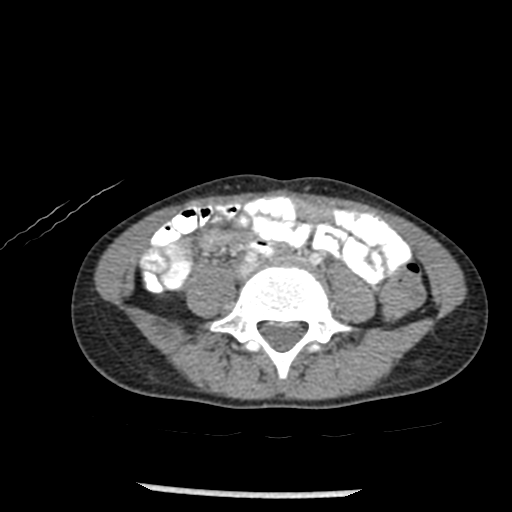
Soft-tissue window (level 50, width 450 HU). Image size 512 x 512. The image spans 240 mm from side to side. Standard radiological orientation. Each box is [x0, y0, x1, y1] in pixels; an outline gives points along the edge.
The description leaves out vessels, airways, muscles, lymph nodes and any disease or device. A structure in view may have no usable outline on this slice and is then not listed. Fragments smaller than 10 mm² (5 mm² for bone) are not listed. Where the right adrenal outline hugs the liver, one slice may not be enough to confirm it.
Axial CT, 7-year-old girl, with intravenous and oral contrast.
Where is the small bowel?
Outline 263,196 294,196 309,202 370,212 392,226 411,247 412,254 397,262 382,282 373,285 358,278 330,254 317,249 276,257 251,250 201,249 180,290 166,288 163,294 146,290 140,274 140,260 155,234 175,214 188,206 240,203; area 32.7 cm².
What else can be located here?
Large bowel: outline 408,259 415,259 421,265 422,279 426,294 425,298 421,304 410,312 390,321 385,319 380,311 382,292 393,270; area 4.5 cm²
Bone: outline 268,266 293,266 310,273 324,291 331,317 349,328 334,332 324,343 316,340 306,343 291,361 284,378 279,376 276,365 261,345 251,350 246,347 246,341 239,341 229,332 210,328 214,322 231,313 245,282 with a hole 264,319 282,322 304,320 309,327 289,351 281,353 273,350 256,329 256,323
Body surface (skin): outline 247,174 273,178 330,178 352,184 417,216 456,244 475,267 487,301 483,339 467,365 443,383 423,391 324,409 240,409 159,398 125,389 102,375 84,355 71,317 76,277 88,252 114,226 155,202 211,180